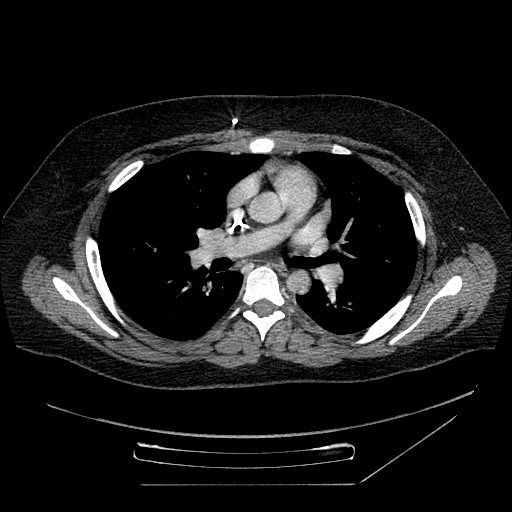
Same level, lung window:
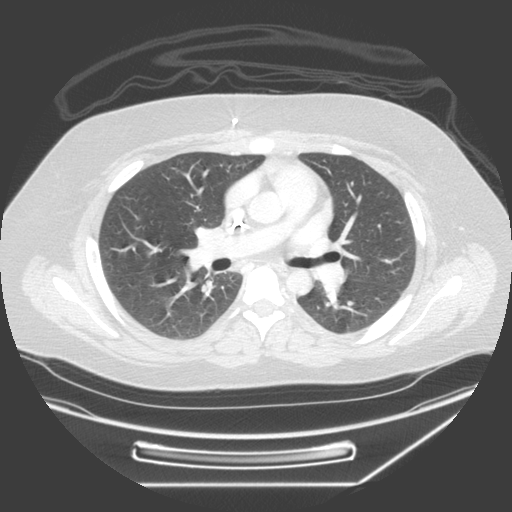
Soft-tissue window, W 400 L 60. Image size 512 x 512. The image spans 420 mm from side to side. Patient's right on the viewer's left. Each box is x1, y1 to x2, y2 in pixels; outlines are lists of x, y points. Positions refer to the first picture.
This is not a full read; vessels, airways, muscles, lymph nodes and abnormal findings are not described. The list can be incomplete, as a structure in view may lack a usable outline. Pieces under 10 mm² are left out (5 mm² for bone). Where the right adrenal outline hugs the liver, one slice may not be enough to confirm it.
CT, axial slice, 16-year-old male, IV and oral contrast given.
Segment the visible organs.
| Label | Position |
|---|---|
| Right lung | outline [198, 151, 257, 156, 257, 167, 236, 181, 225, 194, 225, 216, 221, 223, 211, 228, 198, 227, 195, 230, 197, 245, 184, 251, 192, 270, 201, 267, 209, 270, 218, 258, 229, 259, 228, 269, 241, 275, 241, 285, 229, 307, 202, 334, 190, 339, 171, 339, 144, 327, 120, 305, 102, 269, 98, 234, 106, 206, 112, 194, 123, 184, 147, 166, 177, 154] with a hole [209, 280, 213, 287, 206, 296, 201, 287] with a hole [188, 281, 192, 283, 192, 286, 182, 292, 181, 289] |
| Heart | outline [270, 160, 303, 164, 327, 190, 330, 199, 327, 244, 319, 253, 296, 260, 271, 259, 240, 248, 228, 233, 227, 198, 230, 189] |
| Spinal canal | x1=254 y1=300 x2=271 y2=315 |
| Esophagus | x1=279 y1=266 x2=289 y2=276 |
| Left lung | outline [303, 152, 353, 156, 363, 161, 398, 189, 411, 221, 415, 237, 415, 266, 411, 279, 399, 298, 381, 316, 357, 331, 330, 331, 315, 321, 297, 301, 315, 281, 319, 281, 328, 300, 325, 304, 337, 308, 336, 296, 346, 277, 339, 261, 306, 268, 292, 267, 289, 260, 296, 256, 317, 258, 333, 250, 348, 258, 357, 258, 343, 248, 349, 242, 346, 236, 354, 222, 353, 216, 335, 241, 328, 238, 332, 198, 322, 179, 298, 158] with a hole [349, 301, 352, 302, 351, 310, 341, 307] |
| Bones | outline [55, 278, 59, 278, 65, 282, 72, 289, 79, 300, 116, 334, 113, 335, 109, 333, 99, 325, 79, 303, 65, 298, 54, 285, 53, 280]; outline [89, 240, 93, 241, 97, 246, 101, 271, 107, 288, 111, 295, 112, 304, 117, 316, 111, 312, 104, 302, 92, 278, 86, 258, 86, 244]; outline [135, 162, 140, 162, 141, 166, 118, 187, 111, 190, 109, 187, 117, 175, 126, 167]; x1=244 y1=267 x2=283 y2=305; outline [247, 310, 250, 310, 260, 318, 267, 317, 277, 311, 282, 312, 283, 317, 275, 321, 262, 337, 257, 327, 244, 316, 244, 313]; x1=250 y1=138 x2=273 y2=151; x1=334 y1=146 x2=346 y2=153; outline [407, 297, 409, 297, 410, 299, 405, 311, 401, 317, 386, 332, 369, 341, 360, 341, 379, 319, 399, 302]; outline [454, 276, 458, 276, 461, 279, 461, 287, 459, 290, 452, 295, 445, 295, 436, 299, 427, 308, 423, 317, 418, 323, 411, 330, 392, 343, 391, 340, 393, 338, 406, 330, 421, 316, 430, 300]; outline [408, 194, 414, 199, 421, 213, 425, 231, 425, 239, 423, 241, 417, 236, 414, 229, 412, 216, 406, 203, 406, 196] |
| Skin surface | outline [209, 94, 362, 96, 405, 108, 444, 133, 493, 193, 510, 222, 510, 290, 493, 345, 485, 351, 470, 353, 447, 363, 370, 381, 185, 390, 125, 383, 65, 359, 23, 349, 12, 332, 2, 295, 0, 272, 1, 221, 18, 193, 58, 142, 80, 123, 140, 104] |